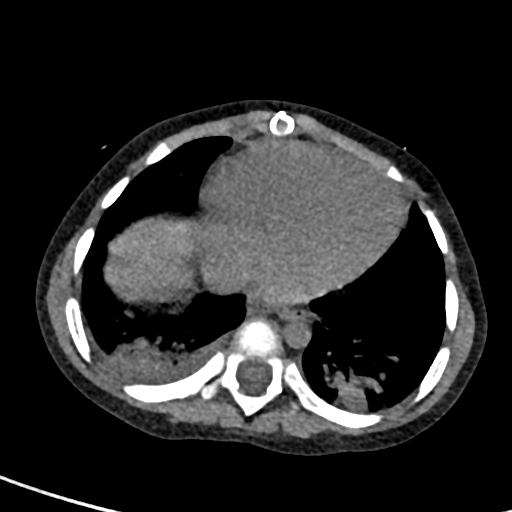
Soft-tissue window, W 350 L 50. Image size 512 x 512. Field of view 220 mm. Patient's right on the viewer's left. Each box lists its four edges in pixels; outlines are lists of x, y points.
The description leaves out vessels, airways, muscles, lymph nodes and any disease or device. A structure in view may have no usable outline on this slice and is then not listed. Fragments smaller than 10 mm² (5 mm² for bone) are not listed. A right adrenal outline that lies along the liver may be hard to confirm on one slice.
CT, axial slice, 3 y, female.
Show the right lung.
Outline (203, 138) (228, 138) (230, 143) (207, 166) (191, 200) (167, 203) (130, 216) (112, 233) (105, 242) (99, 272) (118, 309) (110, 325) (89, 317) (84, 308) (84, 274) (88, 253) (102, 217) (137, 176) (181, 146); left=119, top=320, right=144, bottom=332.
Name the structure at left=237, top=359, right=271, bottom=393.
Spinal canal.
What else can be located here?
Left lung: outline (414, 207) (423, 215) (439, 249) (445, 285) (445, 320) (441, 340) (427, 370) (400, 399) (389, 402) (385, 395) (393, 393) (384, 386) (388, 379) (385, 369) (378, 369) (373, 374) (358, 373) (351, 363) (341, 365) (334, 360) (334, 352) (328, 349) (319, 364) (325, 386) (320, 393) (316, 392) (308, 380) (302, 359) (314, 337) (314, 327) (317, 324) (326, 332) (331, 327) (326, 323) (330, 315) (320, 314) (311, 304) (317, 300) (328, 301) (345, 296) (371, 280) (381, 267) (387, 265) (391, 260) (390, 252) (394, 249) (396, 253) (400, 251) (397, 244) (410, 231) (410, 213) with a hole (375, 333) (382, 340) (380, 349) (396, 353) (404, 361) (403, 366) (393, 366) (382, 356) (366, 356) (360, 361) (346, 353) (372, 351)
Heart: outline (265, 138) (301, 140) (351, 157) (392, 180) (408, 201) (403, 226) (373, 263) (343, 285) (303, 303) (273, 305) (240, 292) (217, 293) (208, 287) (204, 279) (201, 202) (206, 184) (214, 170) (227, 158)
Esophagus: left=278, top=309, right=308, bottom=321
Liver: outline (155, 217) (186, 217) (197, 221) (201, 240) (198, 274) (193, 287) (180, 297) (157, 303) (129, 302) (119, 297) (106, 279) (108, 247) (131, 225)
Skeleton: outline (69, 300) (74, 300) (77, 303) (79, 309) (81, 324) (88, 346) (87, 358) (85, 358) (81, 354) (76, 346) (68, 326) (66, 316) (66, 305); left=74, top=230, right=93, bottom=271; left=102, top=178, right=127, bottom=207; outline (218, 353) (223, 357) (221, 368) (197, 391) (184, 397) (175, 397) (163, 401) (143, 401) (133, 397) (125, 389) (128, 386) (159, 386) (177, 382) (197, 372); left=148, top=144, right=169, bottom=162; outline (232, 355) (240, 355) (242, 357) (238, 362) (235, 370) (235, 379) (238, 385) (236, 390) (238, 393) (251, 398) (258, 398) (264, 396) (267, 393) (268, 387) (273, 378) (273, 367) (269, 361) (271, 359) (277, 359) (281, 363) (281, 390) (258, 409) (249, 414) (245, 412) (232, 392) (221, 382) (221, 379) (227, 368) (227, 361); left=240, top=322, right=273, bottom=353; left=270, top=111, right=294, bottom=135; outline (291, 364) (296, 367) (301, 378) (311, 391) (327, 404) (353, 414) (377, 416) (377, 421) (362, 427) (349, 427) (332, 421) (307, 408) (302, 403) (298, 393) (286, 380) (286, 369); left=388, top=168, right=400, bottom=179; outline (444, 348) (448, 350) (449, 354) (445, 367) (440, 377) (433, 387) (425, 395) (418, 398) (422, 381) (438, 353); left=426, top=212, right=447, bottom=251; left=446, top=282, right=457, bottom=329
Outer skin contour: outline (246, 99) (275, 99) (313, 106) (387, 138) (426, 166) (455, 213) (481, 285) (486, 312) (485, 342) (469, 381) (452, 406) (431, 426) (405, 442) (376, 451) (303, 457) (240, 443) (155, 437) (118, 419) (82, 394) (62, 373) (46, 346) (36, 312) (36, 281) (40, 265) (56, 228) (92, 177) (118, 149) (150, 126) (193, 110)